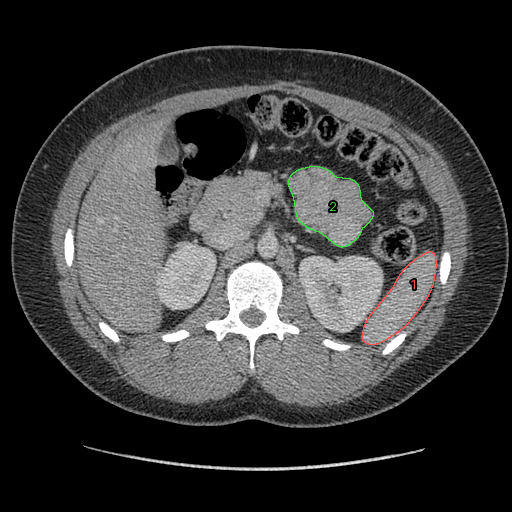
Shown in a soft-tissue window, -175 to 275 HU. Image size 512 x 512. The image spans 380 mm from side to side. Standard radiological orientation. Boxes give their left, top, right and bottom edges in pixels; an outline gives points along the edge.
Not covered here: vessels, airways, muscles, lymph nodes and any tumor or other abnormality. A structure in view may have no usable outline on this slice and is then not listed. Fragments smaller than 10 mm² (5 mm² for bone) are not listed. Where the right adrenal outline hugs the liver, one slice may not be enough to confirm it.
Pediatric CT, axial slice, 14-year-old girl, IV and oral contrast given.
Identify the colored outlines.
1: spleen
2: small intestine
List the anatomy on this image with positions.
Liver: outline (164, 119) (169, 122) (153, 155) (152, 196) (155, 214) (164, 234) (155, 276) (160, 320) (150, 331) (131, 333) (106, 320) (96, 310) (82, 285) (76, 260) (77, 224) (88, 188) (108, 155) (142, 126)
Large intestine: outline (208, 106) (222, 107) (243, 122) (248, 134) (247, 149) (229, 170) (203, 185) (200, 197) (186, 216) (162, 224) (157, 217) (154, 195) (157, 168) (181, 158) (171, 121) (179, 114); outline (267, 93) (304, 102) (313, 120) (328, 113) (383, 138) (398, 148) (407, 159) (411, 186) (400, 189) (395, 181) (374, 180) (357, 164) (340, 155) (334, 142) (325, 147) (310, 132) (285, 135) (277, 128) (257, 128) (245, 101) (250, 96); outline (398, 225) (407, 227) (415, 234) (416, 237) (413, 255) (410, 261) (404, 265) (378, 257) (372, 253) (370, 248) (372, 241) (378, 234); outline (408, 199) (417, 200) (424, 204) (427, 208) (427, 213) (424, 219) (418, 224) (412, 224) (402, 221) (398, 218) (396, 214) (396, 209) (398, 206)
Right kidney: outline (193, 246) (208, 248) (213, 252) (216, 263) (213, 280) (206, 294) (197, 303) (182, 309) (170, 308) (160, 300) (156, 281) (157, 271) (174, 250)
Gallbladder: outline (169, 133) (171, 133) (174, 138) (177, 154) (173, 160) (167, 163) (162, 163) (159, 159) (160, 145) (165, 135)
Duodenum: outline (223, 178) (228, 178) (235, 182) (235, 185) (225, 204) (210, 222) (197, 228) (192, 227) (190, 225) (190, 218) (199, 201) (212, 184)
Pancreas: outline (252, 172) (261, 172) (271, 177) (280, 187) (280, 191) (257, 225) (246, 230) (239, 229) (229, 225) (222, 218) (238, 182) (244, 175)
Spinal canal: outline (253, 308) (258, 310) (262, 314) (262, 319) (255, 325) (248, 325) (243, 321) (242, 316) (245, 312)
Small intestine: outline (309, 166) (319, 166) (337, 177) (354, 180) (359, 186) (361, 199) (373, 211) (372, 218) (362, 228) (358, 237) (346, 246) (334, 244) (318, 231) (306, 227) (296, 216) (288, 179) (296, 170)
Left kidney: outline (311, 255) (324, 256) (334, 261) (351, 255) (361, 255) (375, 261) (382, 270) (383, 286) (377, 302) (365, 318) (347, 333) (335, 333) (327, 329) (310, 313) (300, 282) (299, 267) (300, 262)
Spleen: outline (428, 251) (434, 253) (436, 267) (433, 285) (423, 304) (398, 332) (376, 344) (365, 343) (362, 340) (362, 331) (369, 315) (393, 286) (402, 270) (415, 258)
Bones: outline (68, 230) (71, 231) (70, 232) (72, 235) (73, 242) (73, 258) (70, 265) (68, 265) (66, 262) (64, 253) (64, 240); outline (101, 322) (107, 325) (117, 334) (119, 339) (117, 341) (114, 341) (108, 337) (101, 330) (99, 326); outline (180, 330) (185, 330) (188, 332) (188, 335) (184, 338) (172, 342) (167, 342) (163, 339) (164, 335) (169, 333) (171, 334); outline (251, 262) (259, 262) (270, 267) (279, 277) (282, 292) (277, 307) (278, 318) (299, 330) (295, 334) (284, 332) (282, 339) (279, 339) (274, 332) (261, 334) (254, 344) (252, 368) (250, 367) (249, 341) (243, 334) (229, 331) (218, 340) (215, 332) (205, 326) (210, 321) (222, 320) (229, 313) (228, 279) (234, 270) with a hole (251, 303) (254, 303) (266, 315) (262, 323) (255, 328) (244, 325) (238, 315); outline (326, 339) (336, 343) (347, 345) (349, 347) (346, 350) (333, 349) (324, 344) (323, 341); outline (401, 333) (405, 334) (403, 341) (390, 352) (385, 354) (383, 353) (383, 350) (387, 344); outline (446, 252) (449, 254) (450, 258) (450, 269) (447, 278) (443, 283) (440, 280) (440, 264)
Skin surface: outline (202, 46) (310, 48) (350, 54) (392, 68) (420, 84) (441, 102) (469, 134) (485, 161) (499, 194) (510, 234) (510, 266) (499, 306) (488, 328) (465, 353) (395, 407) (365, 419) (328, 427) (288, 427) (259, 419) (194, 426) (155, 419) (118, 407) (87, 388) (55, 357) (28, 321) (12, 274) (12, 226) (22, 184) (39, 149) (80, 101) (111, 78) (150, 58)